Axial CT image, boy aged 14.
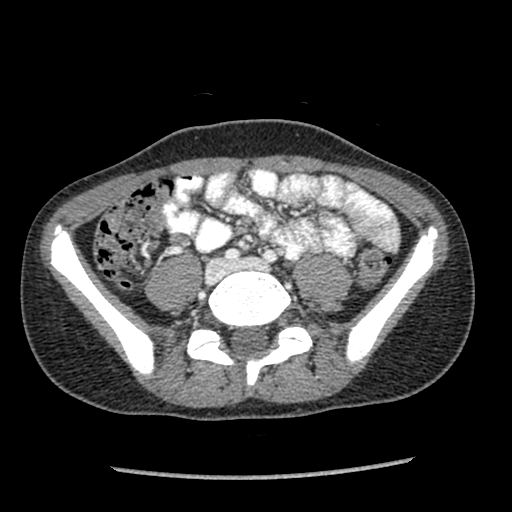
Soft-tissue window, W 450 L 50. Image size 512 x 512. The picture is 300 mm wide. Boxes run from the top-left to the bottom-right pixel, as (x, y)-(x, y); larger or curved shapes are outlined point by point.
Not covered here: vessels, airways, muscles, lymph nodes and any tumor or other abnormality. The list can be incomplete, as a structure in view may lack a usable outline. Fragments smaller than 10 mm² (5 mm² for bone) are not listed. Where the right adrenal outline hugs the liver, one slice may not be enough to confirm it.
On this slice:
[{"structure": "large intestine", "location": ["outline (158, 176) (174, 181) (173, 193) (161, 206) (157, 228) (134, 243) (129, 260) (123, 268) (133, 284) (133, 289) (130, 292) (121, 291) (94, 265) (94, 231) (100, 217) (110, 205)", "(357, 242)-(391, 289)"], "area": "about 20.5 cm² on this slice"},
{"structure": "small intestine", "location": ["outline (247, 168) (267, 170) (281, 179) (288, 174) (303, 173) (338, 175) (353, 182) (394, 213) (400, 231) (397, 252) (392, 253) (373, 240) (362, 238) (351, 266) (327, 253) (307, 255) (289, 263) (275, 247) (258, 238) (258, 225) (251, 218) (212, 207) (201, 190) (191, 197) (187, 207) (203, 217) (229, 224) (233, 231) (227, 240) (216, 250) (205, 254) (197, 250) (186, 234) (169, 232) (165, 228) (162, 209) (175, 195) (175, 177) (189, 174) (206, 179) (215, 172) (235, 174) (239, 192) (282, 223) (300, 218) (315, 223) (324, 216) (343, 219) (335, 209) (323, 207) (310, 199) (287, 206) (273, 198) (257, 195) (245, 180)"], "area": "about 46.7 cm² on this slice"},
{"structure": "skeleton", "location": ["outline (58, 225) (68, 234) (81, 266) (99, 292) (149, 338) (152, 343) (153, 356) (153, 367) (149, 373) (141, 373) (134, 368) (116, 333) (94, 305) (51, 264) (51, 246) (56, 237) (54, 233)", "(187, 329)-(232, 365)", "outline (242, 272) (270, 275) (288, 294) (289, 303) (274, 319) (262, 324) (237, 326) (225, 323) (214, 315) (208, 301) (210, 296) (214, 290) (221, 287) (237, 273)", "outline (295, 326) (303, 328) (307, 332) (312, 341) (309, 348) (301, 353) (290, 355) (283, 361) (263, 365) (259, 369) (257, 378) (254, 383) (252, 385) (248, 384) (246, 371) (248, 362) (259, 361) (267, 356) (272, 350) (275, 350) (279, 346) (279, 333) (287, 327)", "outline (431, 227) (437, 232) (437, 237) (433, 240) (432, 264) (404, 294) (385, 321) (369, 351) (360, 359) (351, 361) (347, 356) (347, 347) (352, 328) (393, 287) (403, 273) (420, 239) (423, 235) (428, 234)"]},
{"structure": "outer skin contour", "location": ["outline (256, 118) (295, 120) (324, 128) (419, 175) (448, 200) (467, 237) (475, 286) (471, 327) (455, 361) (432, 384) (403, 399) (275, 419) (202, 421) (162, 415) (120, 414) (89, 405) (60, 389) (36, 361) (21, 315) (20, 276) (24, 245) (40, 209) (70, 183) (117, 163) (172, 132) (191, 126)"]}]